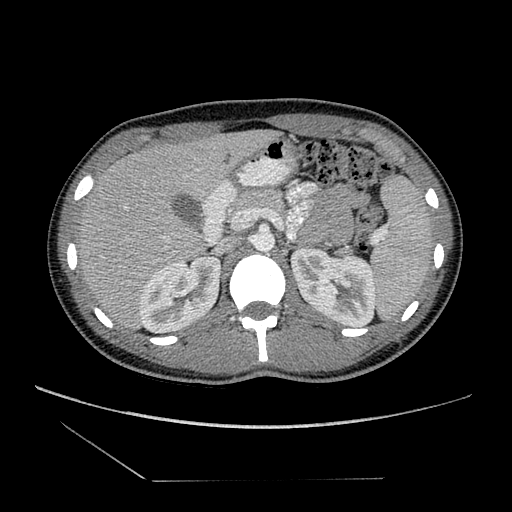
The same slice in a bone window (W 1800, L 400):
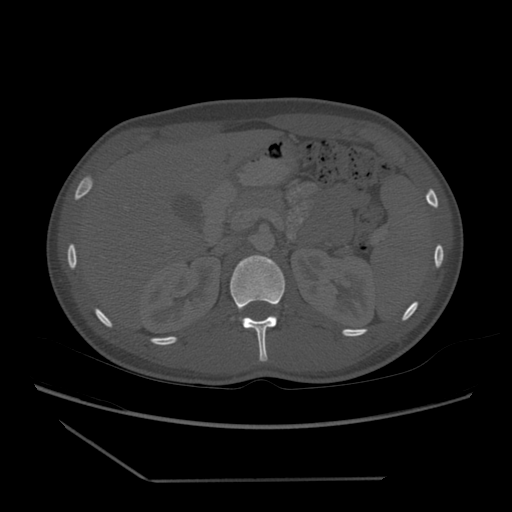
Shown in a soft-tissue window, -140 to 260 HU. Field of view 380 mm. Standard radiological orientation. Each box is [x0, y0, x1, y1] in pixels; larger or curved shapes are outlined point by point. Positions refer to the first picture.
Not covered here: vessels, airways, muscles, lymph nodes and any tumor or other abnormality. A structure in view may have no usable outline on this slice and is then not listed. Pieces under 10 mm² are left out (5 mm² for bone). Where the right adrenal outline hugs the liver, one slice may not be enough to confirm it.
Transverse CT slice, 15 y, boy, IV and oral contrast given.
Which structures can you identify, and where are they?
- Liver: outline 252,130 279,130 282,133 221,178 203,201 186,192 176,193 170,200 173,212 203,238 206,250 195,257 167,263 143,280 136,304 140,329 130,329 115,321 92,292 79,254 81,218 94,184 112,163 134,152 194,142 219,133
- Right kidney: outline 206,256 217,258 220,262 218,292 211,308 175,331 154,333 146,329 138,313 139,296 146,279 168,264 184,261 189,266 194,259
- Gallbladder: [172, 196, 203, 232]
- Duodenum: outline 224,180 230,182 235,188 236,192 223,213 222,231 220,236 215,241 209,241 204,237 203,234 205,225 203,204 219,184
- Pancreas: outline 264,188 283,189 286,202 286,215 284,217 270,207 235,209 231,213 228,227 225,223 225,215 229,206 237,196 238,190; [334, 245, 356, 255]
- Stomach: [233, 138, 299, 187]
- Spinal canal: [247, 301, 268, 318]
- Small intestine: outline 295,179 310,180 321,188 343,181 363,193 370,194 371,197 366,203 351,210 353,232 347,243 334,247 314,247 297,245 288,240 285,231 288,203 284,187
- Left kidney: outline 298,248 322,250 335,258 357,256 368,263 373,277 375,301 373,316 367,324 361,327 343,325 316,310 302,297 290,260 292,252
- Large intestine: outline 309,139 332,140 340,144 352,144 370,149 391,162 395,172 365,192 342,179 329,185 322,185 305,170 299,158 299,145; [355, 202, 383, 250]
- Spleen: outline 396,175 406,177 425,202 431,220 432,249 427,273 418,291 397,315 384,321 376,312 376,284 370,256 389,226 381,187 384,181
- Bones: [67, 243, 77, 268]; [74, 176, 92, 199]; [94, 308, 112, 327]; [150, 335, 176, 346]; [230, 254, 285, 309]; outline 269,315 273,315 276,317 276,324 273,327 269,327 266,329 265,340 267,359 265,361 260,361 256,331 253,328 245,328 242,325 242,318 247,316 255,320 261,320 265,319; [342, 328, 367, 336]; [401, 301, 418, 320]; [425, 188, 438, 208]; [433, 244, 444, 267]
- Skin surface: outline 264,98 309,98 365,108 394,122 417,143 445,180 461,222 461,261 447,303 423,336 399,356 373,371 342,381 303,383 279,377 256,377 226,385 202,385 171,383 133,373 98,352 72,324 58,300 50,278 47,255 48,229 58,195 90,148 123,122 203,102